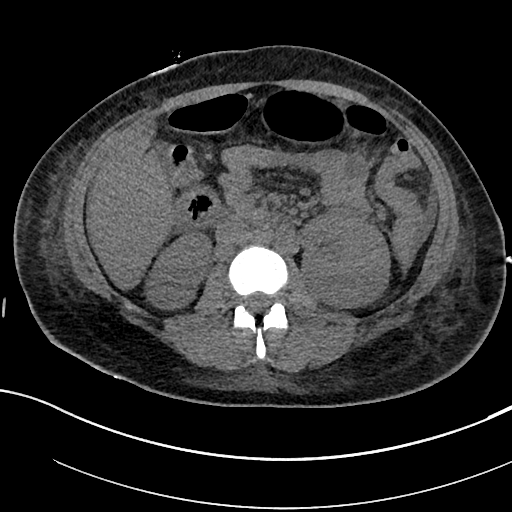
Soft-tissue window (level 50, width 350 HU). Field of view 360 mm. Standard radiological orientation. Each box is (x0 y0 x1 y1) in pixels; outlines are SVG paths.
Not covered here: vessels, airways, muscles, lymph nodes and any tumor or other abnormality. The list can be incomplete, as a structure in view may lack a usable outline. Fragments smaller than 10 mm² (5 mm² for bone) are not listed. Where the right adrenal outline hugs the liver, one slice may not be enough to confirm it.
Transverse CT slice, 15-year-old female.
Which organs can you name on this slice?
Liver, spleen, stomach, small bowel, large bowel, right kidney and left kidney.
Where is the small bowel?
Outline M237 144H256L273 150L300 153L324 149L363 151L372 161L365 179V189L374 216L366 217L341 207L326 208L320 184L312 173L277 166L253 167L252 191L257 204L246 211L227 213L226 200L217 177L228 169L223 165L220 154L226 147Z.
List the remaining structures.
Liver: outline M151 119L155 120L152 143L171 197L172 215L163 242L141 278L132 287L122 290L111 280L90 243V201L97 174L110 152L130 131Z
Spleen: outline M414 215L419 216L420 219L411 247L409 262L406 265L398 253L391 232L392 226L396 220Z
Stomach: outline M285 88L311 92L339 104L346 118L344 136L332 144L311 146L285 141L269 132L262 121V105L270 93Z
Large bowel: outline M157 139L189 144L193 147L195 159L206 173L204 180L221 194L224 203L223 214L212 227L183 232L167 238L174 219L175 202L155 144Z; outline M236 92L245 95L254 104V108L228 131L209 135H189L175 131L166 124L168 113L175 108L222 94Z; (345 103 387 136); outline M398 135H402L410 141V147L421 161V166L402 170L394 181L396 184L411 190L417 195L421 205V212L394 217L390 205L376 193L374 179L390 146Z
Right kidney: outline M191 232L206 233L211 240L212 248L209 268L195 299L187 307L174 312H161L150 308L145 301V283L152 264L173 240Z
Left kidney: outline M336 209L374 224L389 248L387 291L379 303L367 309L345 310L326 305L308 292L302 278L303 251L297 240L300 228Z
Bone: (229 247 287 295); (234 306 255 330); (256 329 265 357); (263 303 286 329)
Body surface (skin): outline M279 44L316 48L350 58L380 72L412 94L439 119L461 147L479 175L501 223L505 247L510 254V269L495 320L479 348L456 371L416 393L345 407H223L172 399L122 381L117 375L103 373L51 341L38 326L26 300L14 260V220L28 177L56 139L93 106L139 78L180 66L210 52Z